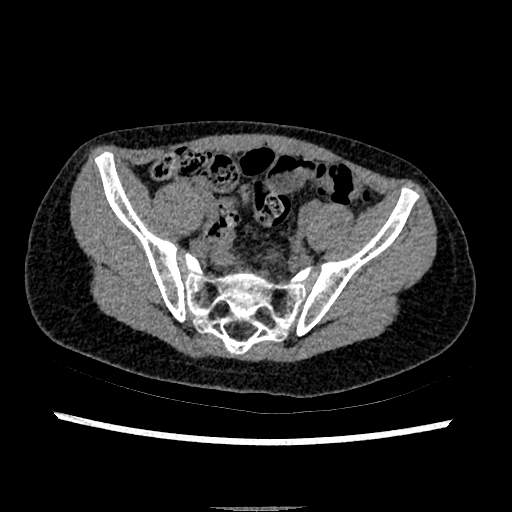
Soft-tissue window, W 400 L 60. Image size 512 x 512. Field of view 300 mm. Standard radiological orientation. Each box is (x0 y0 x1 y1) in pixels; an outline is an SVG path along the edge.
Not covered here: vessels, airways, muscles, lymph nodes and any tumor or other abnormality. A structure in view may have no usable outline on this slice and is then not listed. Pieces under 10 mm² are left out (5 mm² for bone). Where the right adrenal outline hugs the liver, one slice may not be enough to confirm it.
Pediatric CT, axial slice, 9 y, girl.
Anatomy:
| Label | Position |
|---|---|
| Large intestine | outline M179 145L218 152L231 157L239 168V179L234 188L223 193L216 192L193 180L153 179L149 173L151 164L162 154Z; (203 196 243 269); (238 179 292 227); (265 248 281 261); (312 162 372 205) |
| Small intestine | (239 146 314 191) |
| Bones | outline M104 152L113 155L122 189L146 229L175 246L183 283L191 271L186 263V254L195 258L202 274L208 278L223 279L245 273L267 282L287 285L299 272L310 269L301 281L305 297L297 306L284 339H266L253 343L244 352H231L220 337L196 329L197 316L188 305L185 284V318L180 321L174 316L164 301L142 243L107 200L95 161Z with a hole M219 299H225L233 313L224 319L210 320L206 314Z with a hole M261 305L272 310L271 316L277 322L272 330L251 315Z with a hole M236 319L253 323L258 328L246 342L231 339L223 329L226 321Z; outline M402 188L414 191L418 197L395 239L385 249L362 264L352 274L319 321L305 333L298 335L296 331L304 304L320 274L322 265L346 260L361 250L387 221L396 206Z |
| Skin surface | outline M203 120L259 121L321 130L375 146L419 169L457 217L473 263V307L465 327L453 343L424 363L359 388L318 397H288L235 393L158 381L107 365L52 341L37 325L30 311L24 285V263L34 216L61 168L84 143L107 132Z |